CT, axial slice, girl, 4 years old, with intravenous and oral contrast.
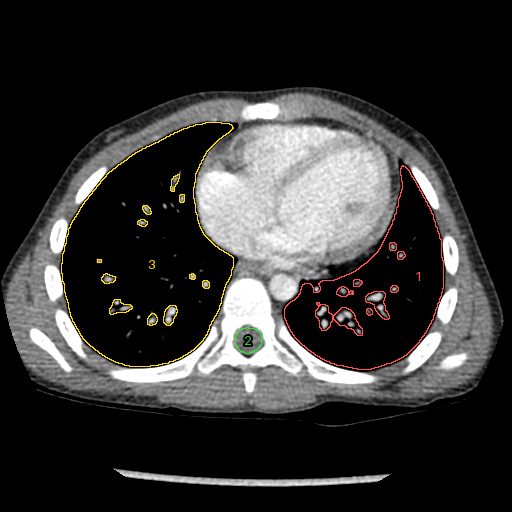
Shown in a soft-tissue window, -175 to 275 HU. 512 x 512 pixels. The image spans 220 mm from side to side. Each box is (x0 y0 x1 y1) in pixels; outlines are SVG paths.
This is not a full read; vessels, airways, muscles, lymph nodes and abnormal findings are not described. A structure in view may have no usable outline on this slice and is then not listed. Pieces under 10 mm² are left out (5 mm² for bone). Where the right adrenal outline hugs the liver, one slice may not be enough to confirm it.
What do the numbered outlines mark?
1: left lung
2: spinal canal
3: right lung
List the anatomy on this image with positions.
- Spinal canal: (235 327 262 353)
- Right lung: outline M205 122L229 123L233 127L206 152L195 174L193 188L195 211L203 233L233 257L231 275L219 309L203 340L182 357L150 366L115 362L82 338L70 316L61 273L68 228L84 201L118 164L174 132Z with a hole M115 299L132 307L125 312L111 314L109 309Z with a hole M170 305H174L177 311L173 321L167 325L163 317Z
- Left lung: outline M402 165L409 170L425 198L441 239L443 288L433 319L419 342L406 355L391 363L371 369L330 363L294 337L284 318V308L298 295L302 284L310 283L313 291L317 292L320 281L333 280L354 271L378 250L398 205Z with a hole M374 291L385 294L383 303L389 316L387 319L365 300Z with a hole M321 304L326 305L332 315L325 330L321 329L315 315Z with a hole M342 307L354 314L362 329L361 335L333 318Z
- Heart: outline M266 124H301L342 130L369 138L385 153L393 175L391 205L378 230L357 251L312 265L292 266L234 253L218 246L208 236L200 217L196 191L202 165L212 151L234 133Z
- Esophagus: (238 259 264 273)
- Skeleton: outline M32 328L38 329L53 343L71 369L68 371L64 369L50 353L32 340L30 337V331Z; (44 266 62 300); (50 220 67 252); outline M58 311H62L67 315L79 336L80 347L84 356L79 355L68 344L62 335L56 323V313Z; (76 168 105 202); outline M213 326L216 329V337L203 351L187 375L176 379L162 380L157 382H134L123 380L114 376L113 373L117 370L156 368L172 364L185 358L205 341Z; outline M240 279L258 281L266 291L270 303V315L274 323L273 335L277 342L301 364L295 374L273 363L264 366L249 362L235 365L223 363L208 373L198 369V363L212 351L223 335L222 321L225 317L226 295L232 284Z with a hole M245 323L257 327L265 340V345L248 360L232 345L235 330Z; (242 103 279 119); (243 373 256 392); outline M281 326H284L289 335L315 358L336 368L358 372L370 376L371 381L364 383H337L314 377L308 371V367L302 362V359L292 347L280 337L279 332Z; outline M433 333H437L440 336V340L436 348L429 357L420 365L412 370L407 371L406 370L411 363V360L409 358L411 354L429 334Z; (412 167 438 208); (438 289 457 322); (443 236 458 273); (443 354 466 367)
- Outer skin contour: outline M300 86L344 92L382 108L423 135L443 161L500 304L497 338L476 382L457 396L416 407L334 403L292 413H193L93 404L72 399L41 385L26 367L2 307L1 271L78 152L114 124L181 96L207 91Z